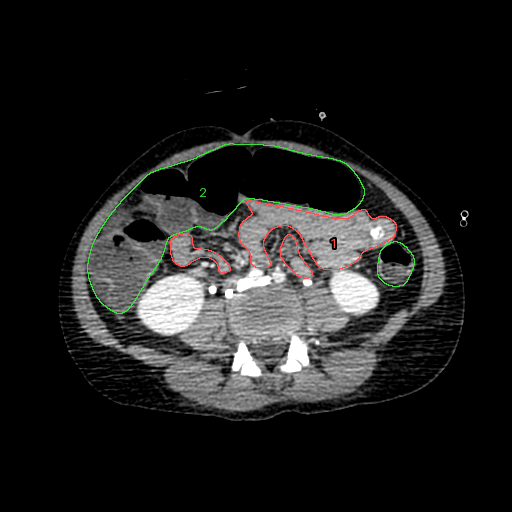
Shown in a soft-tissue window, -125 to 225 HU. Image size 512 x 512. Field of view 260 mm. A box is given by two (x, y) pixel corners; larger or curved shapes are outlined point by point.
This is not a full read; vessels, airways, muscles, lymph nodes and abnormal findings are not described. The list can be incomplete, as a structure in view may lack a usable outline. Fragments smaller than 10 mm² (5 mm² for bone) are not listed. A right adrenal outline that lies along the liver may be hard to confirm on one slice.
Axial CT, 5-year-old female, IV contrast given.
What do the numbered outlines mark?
1: small intestine
2: large intestine
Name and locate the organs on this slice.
Large intestine: outline (229, 143) (274, 145) (340, 160) (359, 178) (364, 188) (363, 198) (355, 208) (340, 215) (246, 198) (214, 229) (196, 226) (169, 237) (161, 259) (126, 311) (116, 313) (103, 305) (90, 284) (87, 263) (92, 243) (111, 212) (150, 172); (377, 241)-(414, 286). Right kidney at outline (173, 274) (184, 274) (198, 280) (203, 290) (203, 301) (195, 319) (187, 328) (174, 334) (161, 334) (149, 328) (141, 320) (138, 315) (138, 306) (143, 294) (154, 283). The small intestine is at outline (182, 233) (187, 233) (191, 235) (192, 243) (195, 248) (208, 249) (220, 255) (227, 262) (230, 267) (230, 270) (222, 273) (220, 272) (218, 270) (217, 264) (208, 257) (200, 257) (184, 266) (176, 264) (172, 260) (170, 254) (170, 239); outline (248, 200) (333, 218) (347, 218) (365, 209) (372, 218) (386, 216) (393, 220) (396, 230) (392, 238) (364, 251) (353, 263) (339, 269) (323, 269) (316, 264) (294, 229) (287, 225) (278, 226) (263, 241) (270, 265) (255, 267) (250, 262) (249, 251) (238, 236) (240, 224) (252, 213) (246, 203); outline (287, 234) (290, 234) (295, 238) (299, 254) (312, 272) (311, 277) (303, 278) (296, 275) (280, 257) (280, 246) (284, 237). Left kidney: (330, 270)-(379, 314). Skeleton at outline (240, 344) (243, 344) (246, 347) (252, 360) (260, 370) (258, 375) (242, 375) (241, 367) (237, 370) (233, 369) (232, 366) (235, 354) (238, 351); outline (295, 336) (306, 347) (308, 363) (306, 365) (302, 365) (298, 371) (289, 372) (282, 369) (281, 367) (286, 363) (288, 359) (287, 356) (291, 340). Outer skin contour: outline (272, 120) (311, 122) (338, 134) (406, 184) (439, 219) (459, 259) (465, 296) (463, 324) (451, 358) (432, 381) (402, 397) (324, 413) (287, 413) (257, 421) (154, 411) (123, 405) (105, 397) (86, 380) (74, 362) (66, 346) (58, 314) (60, 270) (76, 228) (110, 183) (143, 152) (167, 136) (198, 126) (242, 132).